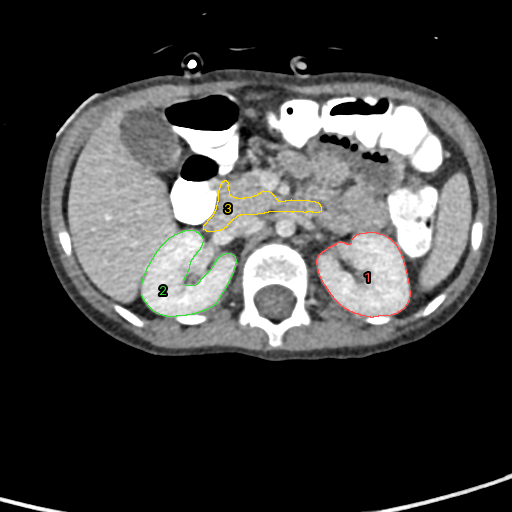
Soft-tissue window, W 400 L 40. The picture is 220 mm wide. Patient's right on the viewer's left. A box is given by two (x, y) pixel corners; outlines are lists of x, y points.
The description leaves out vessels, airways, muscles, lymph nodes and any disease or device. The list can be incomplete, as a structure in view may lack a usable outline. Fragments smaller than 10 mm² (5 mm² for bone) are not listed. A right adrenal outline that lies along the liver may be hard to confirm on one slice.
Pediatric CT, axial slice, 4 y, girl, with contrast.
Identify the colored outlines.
1: left kidney
2: right kidney
3: duodenum
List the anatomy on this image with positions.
| Organ or tissue | Where |
|---|---|
| Liver | outline (168, 98) (178, 99) (161, 107) (135, 105) (120, 117) (118, 123) (118, 136) (124, 149) (164, 185) (173, 218) (179, 227) (152, 253) (132, 300) (122, 302) (104, 293) (80, 264) (68, 221) (72, 177) (86, 143) (114, 110) (133, 102); (242, 90)-(277, 100) |
| Gallbladder | outline (138, 107) (159, 114) (168, 123) (178, 140) (178, 160) (168, 171) (159, 171) (145, 166) (128, 151) (122, 142) (120, 122) (126, 113) |
| Right kidney | outline (184, 230) (195, 230) (203, 238) (200, 249) (190, 262) (184, 284) (196, 284) (222, 254) (233, 254) (236, 263) (225, 289) (213, 306) (192, 314) (166, 316) (153, 311) (142, 298) (142, 278) (159, 247) (169, 237) |
| Large intestine | outline (214, 91) (232, 94) (239, 102) (239, 152) (233, 169) (217, 185) (211, 214) (203, 222) (190, 225) (176, 219) (170, 192) (182, 161) (191, 149) (163, 112) (180, 100); outline (383, 95) (412, 104) (420, 111) (443, 144) (444, 155) (439, 169) (418, 171) (403, 154) (362, 145) (355, 136) (348, 134) (321, 131) (297, 149) (276, 140) (265, 126) (266, 110) (276, 108) (287, 99); outline (423, 186) (432, 186) (437, 191) (433, 241) (427, 254) (420, 258) (412, 258) (400, 248) (388, 210) (386, 195) (390, 191) (401, 187) (416, 190) |
| Duodenum | outline (224, 180) (228, 182) (229, 193) (237, 198) (250, 197) (263, 190) (271, 192) (279, 201) (291, 199) (318, 202) (321, 206) (321, 211) (269, 211) (257, 214) (241, 214) (223, 229) (206, 231) (203, 229) (203, 225) (216, 208) (218, 190) (221, 182) |
| Pancreas | outline (246, 173) (257, 177) (259, 183) (259, 190) (250, 195) (233, 195) (230, 191) (230, 182) (235, 177) |
| Spinal canal | outline (272, 284) (285, 287) (291, 293) (293, 298) (293, 304) (290, 311) (284, 317) (281, 318) (272, 318) (265, 315) (258, 308) (256, 302) (256, 295) (258, 291) (261, 288) |
| Small intestine | outline (321, 133) (352, 137) (361, 147) (402, 155) (408, 172) (428, 182) (414, 188) (399, 185) (386, 191) (384, 201) (393, 229) (391, 236) (375, 229) (336, 235) (315, 219) (324, 210) (323, 201) (335, 199) (358, 181) (346, 177) (340, 184) (326, 187) (298, 180) (278, 161) (277, 154) (286, 150) (303, 150) (310, 139) |
| Left kidney | outline (366, 232) (376, 232) (390, 238) (403, 258) (410, 296) (405, 307) (397, 313) (370, 317) (349, 311) (333, 298) (319, 276) (316, 259) (322, 251) (340, 241) (349, 244) (356, 234) |
| Spleen | outline (457, 172) (464, 173) (468, 179) (470, 224) (467, 241) (460, 257) (446, 277) (430, 289) (420, 291) (417, 286) (418, 278) (432, 252) (441, 195) (448, 180) |
| Bones | (59, 232)-(70, 254); (115, 306)-(142, 326); (177, 315)-(205, 324); outline (271, 244) (287, 246) (295, 251) (302, 259) (306, 271) (303, 308) (309, 321) (306, 324) (301, 323) (287, 328) (281, 334) (278, 345) (270, 343) (268, 333) (261, 327) (252, 326) (248, 322) (242, 324) (240, 321) (245, 309) (243, 277) (246, 262) (256, 250) with a hole (270, 283) (285, 285) (294, 292) (298, 299) (292, 315) (278, 325) (259, 316) (252, 300) (253, 294) (259, 288); (367, 316)-(388, 324); (423, 295)-(444, 314); (472, 222)-(482, 249) |
| Skin surface | outline (217, 68) (274, 70) (290, 76) (325, 72) (371, 72) (393, 76) (434, 90) (450, 100) (469, 119) (491, 164) (497, 196) (497, 221) (487, 266) (469, 298) (450, 319) (419, 339) (372, 355) (279, 361) (236, 353) (150, 353) (109, 335) (76, 306) (62, 286) (48, 255) (40, 215) (46, 164) (58, 131) (85, 100) (105, 90) (152, 76) (192, 78) |